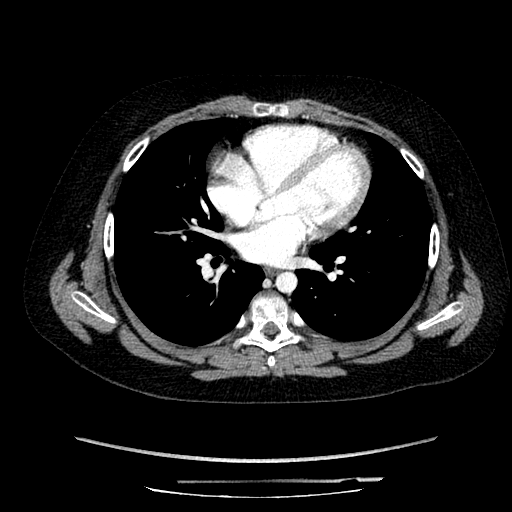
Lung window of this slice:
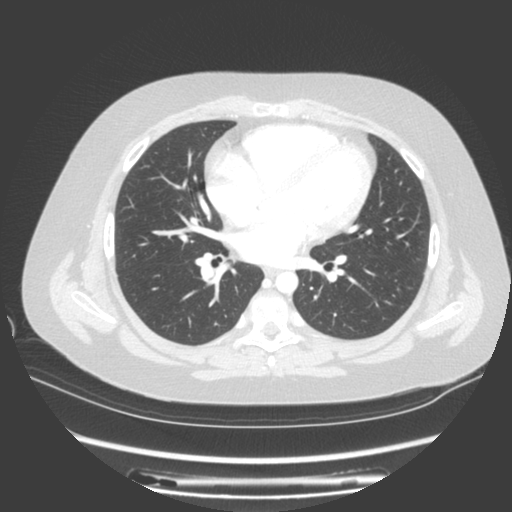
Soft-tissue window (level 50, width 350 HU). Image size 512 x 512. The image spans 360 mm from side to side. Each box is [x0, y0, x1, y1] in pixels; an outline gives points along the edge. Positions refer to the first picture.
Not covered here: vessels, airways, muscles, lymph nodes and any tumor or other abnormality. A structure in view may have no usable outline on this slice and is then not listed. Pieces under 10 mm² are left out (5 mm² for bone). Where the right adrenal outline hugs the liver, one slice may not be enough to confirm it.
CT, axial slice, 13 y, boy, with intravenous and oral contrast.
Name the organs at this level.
Spinal canal, right lung, left lung, heart and esophagus.
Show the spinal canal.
At [261, 323, 280, 339].
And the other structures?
- Right lung: outline 203,120 233,120 236,123 207,152 203,168 206,199 201,195 198,197 207,218 210,218 212,206 223,226 217,231 200,225 196,217 188,220 182,215 185,227 157,229 153,233 168,237 176,234 186,242 186,232 196,232 218,240 228,250 228,255 222,255 217,266 212,264 215,256 209,252 195,260 201,278 214,287 210,305 218,298 222,275 228,269 233,274 236,272 229,261 254,264 263,272 263,278 237,322 228,331 200,345 184,345 155,333 125,299 115,268 114,208 124,178 155,140 178,126
- Left lung: outline 369,134 391,145 421,181 431,218 427,265 415,298 392,325 364,339 340,339 311,327 294,306 292,295 298,286 298,270 318,272 330,282 344,274 339,266 346,260 344,255 337,255 332,268 326,270 322,263 310,256 310,250 332,236 341,232 351,234 358,228 354,221 368,195 376,168 376,155 367,138
- Heart: outline 273,122 306,123 339,134 360,147 372,168 369,188 353,218 307,250 295,263 286,266 244,259 232,244 222,215 206,189 208,174 219,154 251,129
- Esophagus: [265, 267, 279, 277]
- Skeleton: outline 79,292 85,295 101,311 112,317 114,321 107,321 94,313 86,310 74,299 74,295; [104, 214, 113, 256]; outline 145,139 147,139 147,143 139,156 129,168 124,169 124,161 129,153 136,145; [238, 317, 244, 327]; outline 261,298 268,300 276,298 284,303 287,313 285,325 293,335 298,337 296,342 287,343 272,351 268,351 253,343 239,342 241,338 246,337 252,331 254,326 252,319 253,305 with a hole 268,322 273,322 280,330 276,337 271,341 268,340 262,332 264,326; [256, 104, 290, 116]; [268, 357, 274, 365]; [293, 314, 301, 325]; outline 402,150 413,156 420,164 423,170 423,175 421,177 415,172 404,158; outline 452,302 463,303 463,305 456,313 447,319 438,321 423,329 418,328 420,324 437,315; [428, 225, 439, 266]
- Outer skin contour: outline 218,73 344,74 379,80 414,94 450,126 481,183 510,270 510,295 501,326 493,349 479,366 448,383 412,387 349,401 178,401 152,397 98,377 72,361 34,328 26,313 23,297 28,252 50,196 83,136 113,104 144,86 179,76